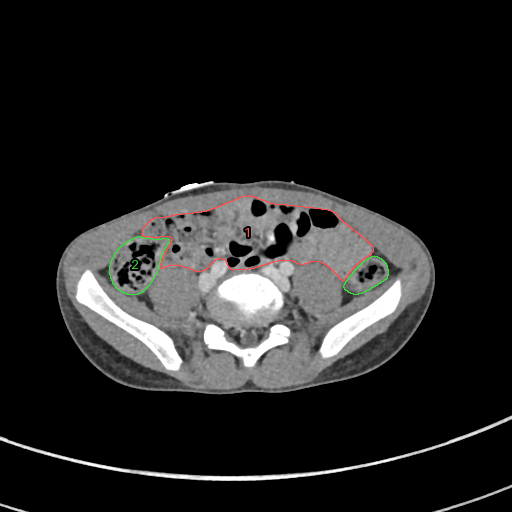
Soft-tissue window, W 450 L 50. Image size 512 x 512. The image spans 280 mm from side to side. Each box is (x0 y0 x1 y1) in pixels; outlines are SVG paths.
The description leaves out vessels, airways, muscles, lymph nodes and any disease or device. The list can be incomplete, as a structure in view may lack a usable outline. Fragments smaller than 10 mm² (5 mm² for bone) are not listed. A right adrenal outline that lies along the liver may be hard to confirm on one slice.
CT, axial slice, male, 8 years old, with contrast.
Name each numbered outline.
1: small bowel
2: large bowel
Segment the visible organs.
Small bowel: outline M248 195L275 204L331 210L365 238L373 246V251L344 280L319 261L299 264L278 260L254 268L231 269L224 259L219 258L202 271L180 265L160 268L172 239L169 236H143L142 229L151 219L205 211Z
Large bowel: (109 236 169 294); (343 256 388 294)
Bone: outline M86 271L93 275L106 295L121 310L136 319L154 326L171 340L180 359V364L176 369L165 367L160 359L141 340L77 299L78 283Z; outline M211 324L218 327L223 332V335L227 341L234 344L240 349L257 347L268 338L271 328L278 324L286 327L289 331V334L287 340L284 343L266 350L252 365L247 366L239 355L225 349L212 348L206 343L204 340V332L206 327Z; (218 274 282 314); outline M396 282H398L400 286V296L395 308L387 315L358 332L338 352L325 357L321 352V347L328 332L343 320L374 302Z
Body surface (skin): outline M264 180L301 184L372 210L404 226L425 245L435 274L433 292L421 322L407 342L390 359L356 377L275 393L254 390L247 393L150 391L119 383L97 369L74 342L58 302L56 276L68 245L83 232L167 194L200 189L212 182L257 183Z